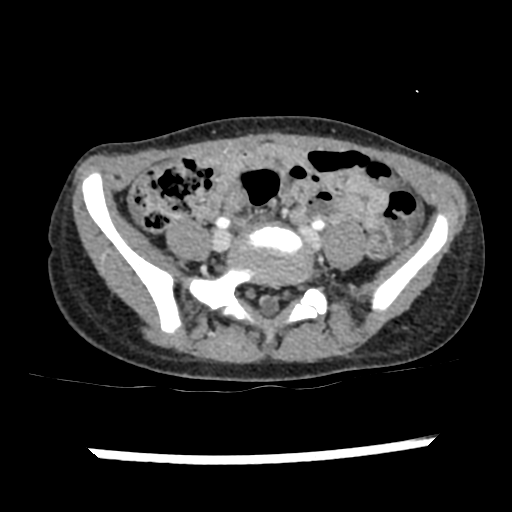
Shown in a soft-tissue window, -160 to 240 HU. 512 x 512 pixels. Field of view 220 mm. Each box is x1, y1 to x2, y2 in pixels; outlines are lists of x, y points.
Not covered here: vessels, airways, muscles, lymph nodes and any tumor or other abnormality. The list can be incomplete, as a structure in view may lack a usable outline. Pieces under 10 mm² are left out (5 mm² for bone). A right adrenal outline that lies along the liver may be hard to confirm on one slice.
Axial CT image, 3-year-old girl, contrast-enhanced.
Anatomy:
- Small intestine: outline [262, 143, 300, 149, 351, 148, 380, 160, 419, 201, 420, 213, 409, 241, 386, 257, 373, 259, 365, 249, 364, 230, 356, 223, 321, 218, 293, 222, 289, 213, 296, 202, 279, 195, 283, 177, 270, 165, 241, 167, 222, 195, 218, 214, 213, 219, 205, 219, 200, 208, 214, 192, 218, 176, 203, 156, 242, 150]
- Large intestine: outline [182, 156, 201, 160, 209, 165, 214, 171, 214, 185, 192, 214, 177, 219, 161, 231, 149, 231, 140, 226, 130, 212, 130, 188, 134, 180, 148, 168]; x1=223 y1=167 x2=281 y2=215
- Bones: outline [93, 173, 97, 173, 101, 178, 105, 205, 111, 222, 120, 237, 140, 257, 166, 272, 172, 278, 172, 294, 180, 321, 180, 324, 172, 332, 166, 332, 161, 328, 158, 310, 145, 284, 88, 211, 82, 185, 84, 180]; outline [230, 270, 249, 271, 249, 279, 238, 283, 234, 288, 233, 294, 248, 315, 248, 318, 238, 318, 231, 313, 225, 313, 224, 310, 226, 307, 224, 305, 214, 309, 199, 300, 190, 290, 190, 284, 193, 280, 217, 280]; x1=250 y1=226 x2=301 y2=252; x1=289 y1=289 x2=326 y2=321; outline [439, 215, 443, 216, 447, 222, 447, 236, 445, 242, 415, 273, 388, 306, 384, 309, 374, 308, 373, 300, 377, 289, 421, 248, 429, 237]
- Skin surface: outline [285, 115, 320, 117, 363, 128, 433, 156, 462, 176, 475, 198, 481, 219, 484, 269, 477, 299, 458, 331, 432, 353, 407, 363, 274, 383, 201, 381, 163, 375, 114, 358, 79, 336, 61, 314, 52, 293, 48, 240, 56, 200, 80, 158, 98, 146, 146, 139, 205, 122]